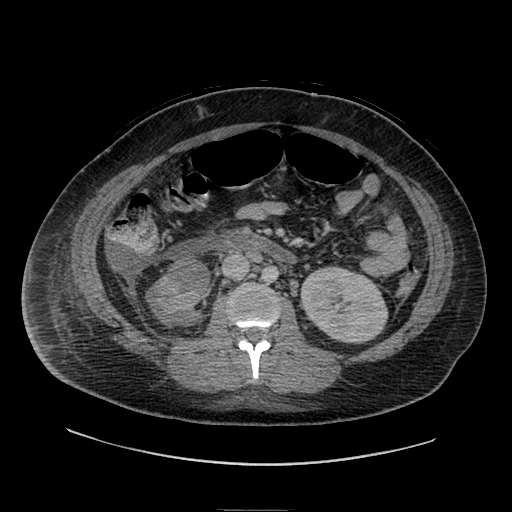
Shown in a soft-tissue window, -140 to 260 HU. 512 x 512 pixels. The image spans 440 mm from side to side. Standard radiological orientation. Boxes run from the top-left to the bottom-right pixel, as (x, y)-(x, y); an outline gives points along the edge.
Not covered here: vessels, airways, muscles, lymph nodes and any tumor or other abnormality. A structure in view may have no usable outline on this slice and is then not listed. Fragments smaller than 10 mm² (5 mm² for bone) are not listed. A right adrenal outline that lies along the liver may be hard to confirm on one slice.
Transverse CT slice, 15 y, boy, with intravenous and oral contrast.
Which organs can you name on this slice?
Spinal canal, duodenum, small intestine, large intestine, right kidney and left kidney.
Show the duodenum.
Outline (239, 229) (250, 230) (274, 242) (296, 256) (298, 260) (293, 264) (289, 264) (274, 258) (266, 253) (253, 249) (226, 249) (222, 243) (223, 237) (227, 233).
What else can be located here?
- Spinal canal: (245, 326)-(261, 341)
- Small intestine: (234, 201)-(286, 220); outline (371, 172) (377, 174) (380, 180) (380, 188) (377, 194) (374, 196) (365, 195) (348, 210) (340, 211) (334, 200) (334, 195) (340, 191) (356, 190) (361, 185) (364, 177); (360, 204)-(410, 278)
- Large intestine: outline (258, 127) (275, 132) (301, 131) (333, 142) (356, 155) (362, 171) (349, 183) (325, 186) (301, 177) (284, 160) (272, 173) (247, 188) (213, 187) (203, 209) (165, 214) (156, 205) (153, 216) (158, 247) (150, 255) (140, 256) (125, 244) (104, 236) (104, 226) (118, 215) (133, 192) (172, 169) (193, 147); outline (411, 262) (414, 263) (420, 271) (419, 278) (414, 287) (405, 296) (401, 298) (395, 298) (393, 296) (393, 293) (399, 287) (399, 281) (404, 275) (408, 264)
- Right kidney: outline (183, 258) (195, 259) (209, 271) (207, 292) (193, 305) (195, 309) (204, 314) (204, 317) (195, 324) (172, 326) (159, 319) (149, 305) (145, 294) (175, 261)
- Left kidney: outline (327, 267) (343, 268) (373, 282) (387, 309) (387, 321) (377, 335) (362, 342) (341, 341) (325, 332) (309, 317) (301, 300) (302, 285) (311, 273)
- Bones: (236, 318)-(272, 327); outline (242, 340) (245, 340) (250, 343) (254, 349) (255, 346) (263, 340) (267, 341) (270, 345) (266, 350) (264, 350) (260, 354) (258, 363) (258, 376) (256, 378) (253, 376) (248, 352) (246, 350) (242, 350) (238, 345)
- Skin surface: outline (256, 85) (332, 94) (381, 112) (397, 122) (434, 156) (463, 198) (475, 224) (485, 262) (485, 309) (475, 338) (444, 382) (428, 396) (380, 415) (321, 425) (206, 425) (139, 413) (89, 395) (55, 377) (35, 353) (22, 317) (24, 267) (44, 217) (72, 177) (119, 135) (156, 110) (212, 90)